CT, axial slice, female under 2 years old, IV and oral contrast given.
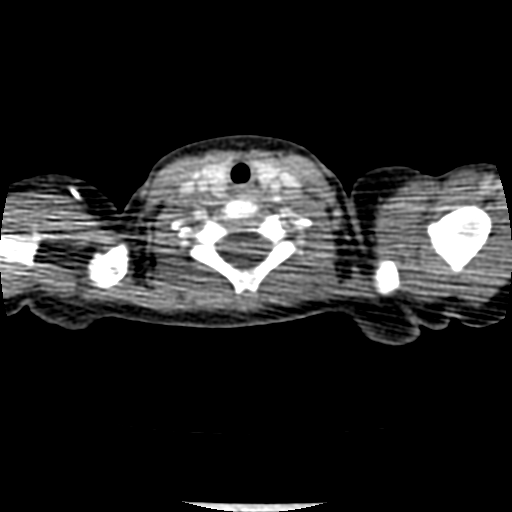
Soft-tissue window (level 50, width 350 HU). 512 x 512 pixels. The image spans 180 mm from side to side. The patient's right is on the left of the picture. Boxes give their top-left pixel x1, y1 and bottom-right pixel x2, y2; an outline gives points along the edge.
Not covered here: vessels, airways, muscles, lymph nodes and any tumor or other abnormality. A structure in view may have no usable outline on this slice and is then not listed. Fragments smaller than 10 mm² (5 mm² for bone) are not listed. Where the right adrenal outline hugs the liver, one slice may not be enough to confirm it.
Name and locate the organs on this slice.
Spinal canal: x1=223 y1=234 x2=266 y2=265
Esophagus: x1=225 y1=182 x2=263 y2=194
Bones: x1=0 y1=236 x2=39 y2=265; x1=90 y1=246 x2=126 y2=287; outline [208, 221, 215, 223, 225, 231, 213, 243, 218, 256, 234, 270, 241, 274, 245, 272, 252, 279, 255, 270, 269, 257, 276, 244, 286, 241, 290, 242, 293, 245, 293, 250, 262, 278, 254, 291, 245, 288, 237, 293, 234, 285, 226, 276, 191, 255, 191, 251, 196, 246, 203, 246, 205, 244, 194, 235, 179, 235, 181, 229, 185, 227, 194, 235, 201, 231]; x1=221 y1=200 x2=250 y2=217; x1=258 y1=215 x2=284 y2=240; x1=377 y1=261 x2=398 y2=292; outline [466, 206, 474, 206, 481, 210, 488, 217, 490, 227, 481, 247, 459, 271, 455, 271, 437, 252, 428, 233, 428, 227, 454, 211, 457, 208, 455, 207]
Skin surface: outline [227, 135, 261, 135, 292, 142, 343, 176, 356, 176, 389, 166, 430, 172, 473, 164, 488, 168, 510, 200, 510, 206, 507, 206, 511, 229, 511, 276, 507, 299, 510, 306, 488, 323, 450, 326, 409, 341, 384, 343, 370, 338, 347, 321, 329, 315, 231, 328, 170, 326, 130, 320, 109, 320, 69, 328, 1, 304, 0, 229, 4, 210, 1, 201, 17, 184, 34, 176, 59, 174, 78, 178, 107, 194, 120, 197, 130, 193, 172, 151, 193, 142]